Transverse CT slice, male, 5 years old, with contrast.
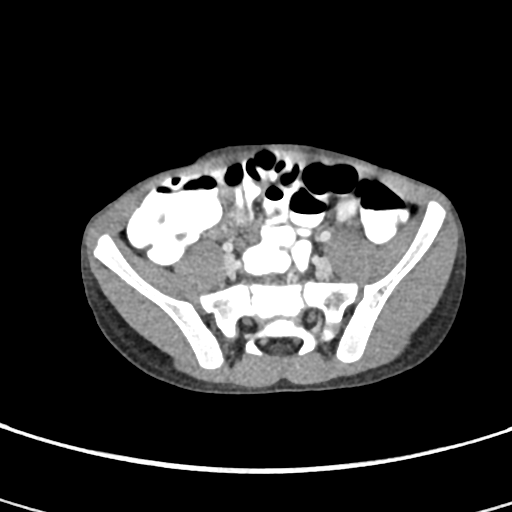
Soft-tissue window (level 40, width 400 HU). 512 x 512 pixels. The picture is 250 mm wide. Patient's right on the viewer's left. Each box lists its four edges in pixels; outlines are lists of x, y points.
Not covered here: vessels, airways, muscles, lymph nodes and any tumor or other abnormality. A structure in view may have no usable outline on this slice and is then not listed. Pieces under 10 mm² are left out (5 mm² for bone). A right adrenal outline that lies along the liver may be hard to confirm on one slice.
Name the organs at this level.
Large intestine and small intestine.
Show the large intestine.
Outline (198, 170) (209, 171) (219, 180) (221, 218) (172, 264) (159, 264) (130, 243) (127, 235) (130, 217) (160, 180); outline (317, 158) (351, 164) (364, 176) (389, 185) (407, 203) (408, 220) (388, 240) (376, 244) (364, 234) (359, 201) (355, 197) (343, 198) (312, 232) (309, 238) (310, 262) (305, 271) (300, 272) (293, 267) (284, 273) (258, 276) (247, 273) (242, 253) (259, 240) (262, 225) (276, 225) (289, 219) (289, 197) (300, 184) (302, 168).
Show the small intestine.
Outline (263, 146) (305, 162) (298, 174) (297, 187) (288, 195) (288, 218) (277, 223) (263, 223) (257, 241) (241, 250) (229, 239) (206, 237) (203, 234) (215, 227) (224, 214) (221, 182) (212, 170) (243, 160); outline (350, 198) (355, 199) (358, 203) (357, 214) (351, 219) (345, 221) (336, 221) (334, 218) (334, 214) (337, 205) (344, 199).
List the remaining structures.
- Skeleton: outline (105, 234) (110, 237) (130, 267) (145, 282) (164, 295) (191, 304) (217, 342) (223, 359) (218, 367) (209, 369) (201, 366) (190, 343) (174, 320) (155, 302) (130, 285) (94, 255) (99, 238); outline (308, 282) (354, 283) (357, 286) (354, 300) (344, 308) (337, 330) (329, 339) (322, 337) (319, 328) (323, 327) (326, 319) (324, 311) (317, 306) (308, 305) (304, 300) (303, 307) (294, 316) (240, 316) (235, 322) (235, 333) (231, 337) (222, 331) (216, 323) (214, 313) (206, 311) (200, 301) (201, 296) (239, 284) (248, 287) (253, 284) (298, 284) (301, 286) (302, 299) (304, 285); left=246, top=340, right=261, bottom=355; outline (280, 319) (290, 320) (296, 327) (300, 327) (309, 333) (313, 337) (315, 342) (313, 348) (304, 354) (300, 354) (299, 351) (304, 344) (304, 340) (301, 337) (296, 335) (259, 336) (257, 334) (262, 331) (268, 324); outline (431, 201) (439, 204) (445, 212) (435, 237) (387, 297) (372, 326) (362, 354) (354, 361) (343, 362) (337, 356) (338, 347) (356, 307) (363, 298) (364, 287) (385, 277) (404, 256) (418, 232)
- Outer skin contour: outline (289, 142) (322, 148) (408, 176) (437, 189) (452, 204) (465, 236) (467, 265) (461, 302) (447, 336) (422, 363) (398, 375) (368, 385) (327, 391) (294, 390) (255, 395) (203, 393) (171, 385) (140, 370) (106, 338) (88, 303) (82, 281) (80, 248) (89, 222) (107, 204) (138, 182) (178, 168) (215, 148) (234, 144) (267, 147)